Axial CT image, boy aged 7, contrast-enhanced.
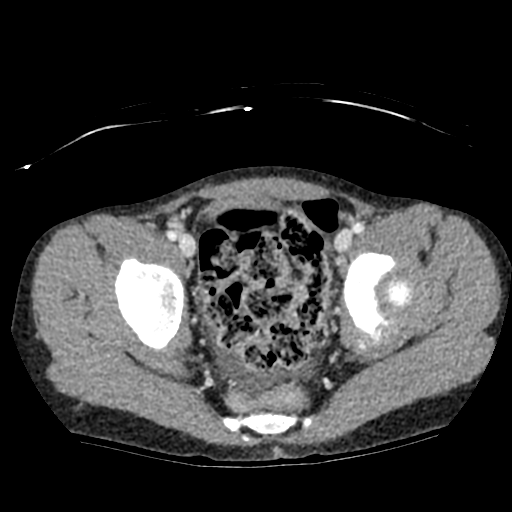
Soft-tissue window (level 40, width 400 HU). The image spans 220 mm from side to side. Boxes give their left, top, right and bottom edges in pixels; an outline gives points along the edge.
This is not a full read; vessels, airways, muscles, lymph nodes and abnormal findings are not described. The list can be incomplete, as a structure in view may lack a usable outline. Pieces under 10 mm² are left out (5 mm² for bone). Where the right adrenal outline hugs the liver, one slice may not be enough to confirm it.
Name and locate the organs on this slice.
| Organ or tissue | Where |
|---|---|
| Large bowel | outline (318, 197) (337, 200) (341, 219) (327, 241) (332, 275) (327, 341) (304, 372) (276, 378) (262, 377) (225, 352) (206, 323) (196, 265) (198, 240) (210, 221) (224, 212) (235, 209) (278, 212) |
| Bladder | outline (238, 196) (255, 196) (269, 200) (275, 203) (276, 205) (268, 207) (234, 205) (212, 211) (208, 210) (207, 208) (208, 205) (213, 201) |
| Rectum | outline (284, 383) (299, 384) (309, 392) (309, 403) (304, 409) (295, 412) (284, 412) (265, 408) (255, 408) (244, 412) (236, 412) (230, 408) (225, 399) (230, 392) (235, 390) (244, 391) (257, 398) (270, 388) |
| Head of the left femur | outline (396, 278) (402, 278) (407, 280) (412, 286) (411, 299) (407, 303) (400, 306) (393, 305) (388, 299) (386, 293) (387, 285) (390, 281) |
| Remaining bones | outline (132, 258) (143, 264) (168, 268) (177, 276) (183, 289) (183, 305) (178, 328) (161, 348) (144, 343) (127, 323) (118, 306) (115, 281) (124, 260); outline (267, 414) (292, 417) (295, 418) (295, 420) (291, 425) (284, 430) (274, 433) (263, 433) (243, 423) (241, 423) (235, 430) (232, 430) (224, 423) (224, 419) (226, 418) (236, 419) (239, 421) (248, 418) (252, 415); left=304, top=419, right=310, bottom=425; outline (364, 253) (387, 255) (394, 262) (394, 265) (380, 277) (373, 287) (374, 299) (377, 303) (376, 310) (387, 322) (387, 324) (381, 322) (375, 327) (376, 332) (379, 330) (377, 339) (356, 326) (344, 299) (344, 285) (348, 269) (352, 262) |
| Body surface (skin) | outline (256, 166) (314, 170) (375, 192) (431, 202) (472, 216) (494, 234) (510, 253) (507, 299) (510, 303) (487, 363) (467, 398) (443, 425) (414, 437) (360, 451) (274, 461) (217, 461) (173, 456) (89, 437) (71, 429) (40, 392) (14, 336) (13, 314) (18, 285) (33, 246) (52, 227) (81, 214) (152, 198) (219, 172) |